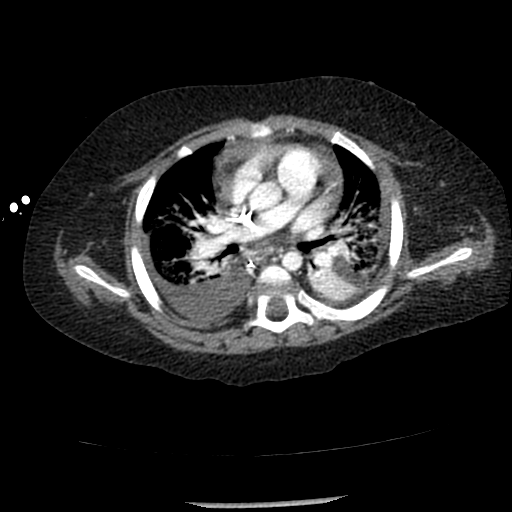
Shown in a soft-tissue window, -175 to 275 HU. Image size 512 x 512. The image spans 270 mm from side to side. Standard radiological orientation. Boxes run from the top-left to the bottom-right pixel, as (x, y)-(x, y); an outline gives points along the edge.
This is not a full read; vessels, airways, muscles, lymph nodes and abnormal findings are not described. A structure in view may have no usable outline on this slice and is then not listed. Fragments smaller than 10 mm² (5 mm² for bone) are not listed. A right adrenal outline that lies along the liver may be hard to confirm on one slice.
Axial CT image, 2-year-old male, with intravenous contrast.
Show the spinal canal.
At (266, 297)-(287, 318).
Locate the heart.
Outline (300, 141) (321, 143) (335, 157) (341, 173) (337, 209) (326, 221) (303, 231) (283, 234) (262, 231) (249, 222) (232, 201) (236, 169) (275, 144); 22.9 cm².
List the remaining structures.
- Right lung: outline (213, 140) (225, 143) (218, 202) (215, 209) (201, 220) (202, 227) (195, 234) (189, 253) (191, 274) (187, 282) (174, 284) (162, 278) (150, 262) (142, 230) (144, 213) (160, 175) (175, 161); 20.2 cm²
- Thymus: outline (271, 139) (274, 140) (271, 145) (244, 159) (236, 166) (233, 172) (230, 202) (225, 206) (220, 205) (216, 197) (212, 177) (215, 171) (215, 157) (223, 150) (225, 144) (231, 140) (261, 141); 4.7 cm²
- Esophagus: (243, 256)-(260, 271)
- Left lung: (334, 146)-(380, 210); 5.2 cm²
- Bones: outline (76, 266) (84, 266) (89, 268) (105, 283) (114, 288) (120, 288) (128, 294) (126, 296) (122, 296) (104, 285) (80, 275) (76, 271); outline (133, 248) (135, 248) (140, 255) (145, 270) (157, 295) (158, 309) (155, 308) (148, 301) (137, 282) (132, 265); outline (151, 178) (154, 179) (153, 189) (141, 219) (138, 221) (136, 219) (135, 213) (137, 198) (140, 190); (179, 146)-(191, 156); outline (262, 295) (269, 297) (266, 303) (265, 310) (265, 317) (268, 320) (273, 322) (281, 322) (287, 317) (289, 311) (284, 296) (290, 295) (293, 297) (295, 306) (300, 311) (308, 314) (312, 318) (312, 323) (310, 324) (304, 321) (297, 321) (280, 332) (272, 331) (270, 329) (258, 325) (251, 325) (246, 329) (245, 324) (250, 320) (254, 320) (258, 317) (258, 298); (248, 123)-(270, 136); (261, 266)-(289, 282); outline (384, 287) (385, 292) (378, 304) (370, 312) (354, 320) (330, 319) (325, 317) (319, 318) (312, 312) (312, 310) (308, 306) (302, 303) (298, 298) (298, 294) (302, 291) (312, 299) (330, 308) (336, 310) (345, 310) (353, 307) (374, 292); outline (336, 132) (339, 132) (341, 135) (354, 143) (362, 150) (370, 160) (372, 166) (366, 163) (343, 145) (337, 142) (332, 142) (331, 140); (389, 201)-(403, 266); outline (461, 248) (471, 249) (470, 254) (466, 258) (439, 265) (429, 271) (415, 276) (408, 275) (413, 270) (423, 268) (426, 266) (431, 266) (446, 259)
- Skin surface: outline (311, 76) (360, 79) (398, 94) (467, 145) (489, 167) (510, 212) (510, 296) (504, 303) (467, 321) (388, 343) (323, 373) (250, 385) (189, 379) (115, 359) (68, 337) (39, 315) (28, 298) (23, 280) (23, 256) (32, 207) (69, 155) (106, 117) (134, 100) (171, 88) (258, 84)